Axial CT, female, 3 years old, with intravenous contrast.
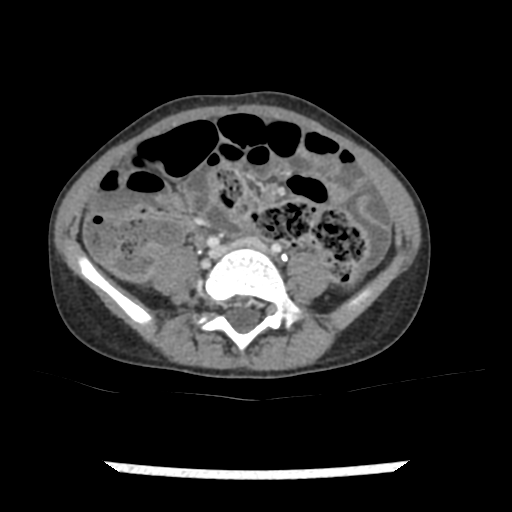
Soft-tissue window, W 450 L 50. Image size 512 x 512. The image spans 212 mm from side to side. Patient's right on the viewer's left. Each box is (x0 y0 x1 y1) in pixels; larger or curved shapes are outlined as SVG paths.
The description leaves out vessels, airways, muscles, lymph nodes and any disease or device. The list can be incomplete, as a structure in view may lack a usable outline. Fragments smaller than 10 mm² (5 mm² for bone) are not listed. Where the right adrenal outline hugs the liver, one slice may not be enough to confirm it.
Anatomy:
Large intestine at outline M240 111L253 113L264 121V144L243 148L220 139L197 168L178 181L167 180L186 208L185 241L166 251L148 279L141 284L126 281L100 266L88 252L82 235L86 204L100 176L113 167L134 168L130 158L142 140L197 118Z; outline M224 166L235 168L253 195L265 205L304 198L318 205L338 208L353 217L371 242L369 253L357 270L355 285L346 288L334 283L314 251L289 248L279 241L261 238L247 222L231 216L218 201L211 179L213 169Z; 37.7 cm². Small intestine: outline M267 118L292 120L339 142L356 156L381 194L391 215L393 233L382 259L364 277L359 275V271L373 247L372 237L364 224L336 204L314 201L290 192L276 178L262 179L233 164H218L209 171V186L217 204L227 216L246 224L251 230L249 235L230 236L212 229L190 211L181 183L208 160L222 141L242 150L265 146L269 142Z; 20.2 cm². Bones at outline M81 258H85L111 286L143 309L149 315L150 319L143 323L135 321L107 292L88 279L82 273L79 264V260Z; outline M241 249H251L268 258L281 278L287 297L298 309L296 317L289 325L283 316L278 327L267 326L242 349L222 329L207 330L202 327L216 317L222 316L236 332L245 334L277 311V306L272 301L255 295L234 294L226 299L216 300L207 292L206 281L214 267L226 254Z. The skin surface is at outline M255 92L284 93L317 106L375 147L409 182L425 212L430 239L427 282L413 319L393 343L367 359L335 369L274 379L191 375L125 363L90 348L64 322L51 287L48 232L52 211L61 191L101 147L152 110L190 96Z.